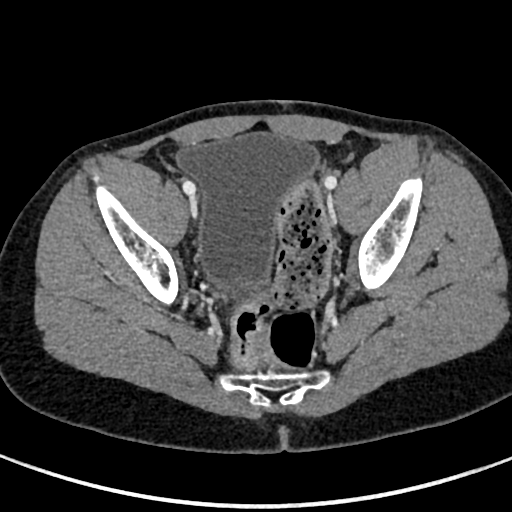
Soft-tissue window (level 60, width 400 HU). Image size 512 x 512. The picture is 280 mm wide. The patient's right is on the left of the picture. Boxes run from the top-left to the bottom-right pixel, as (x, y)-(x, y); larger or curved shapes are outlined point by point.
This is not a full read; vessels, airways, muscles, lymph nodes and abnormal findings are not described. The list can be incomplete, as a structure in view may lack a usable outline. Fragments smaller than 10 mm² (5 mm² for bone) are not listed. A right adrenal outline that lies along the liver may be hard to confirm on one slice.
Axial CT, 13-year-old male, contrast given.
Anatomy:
The bladder is at outline (255, 131) (304, 142) (317, 149) (319, 159) (313, 172) (290, 187) (279, 204) (268, 282) (253, 288) (214, 285) (206, 279) (197, 254) (202, 192) (197, 181) (177, 165) (176, 153) (194, 144). Large bowel at outline (311, 177) (320, 186) (333, 238) (328, 292) (311, 309) (271, 312) (262, 330) (262, 350) (267, 366) (258, 371) (236, 370) (230, 365) (228, 349) (232, 310) (243, 294) (265, 290) (272, 284) (280, 209) (289, 191). Rectum: outline (288, 311) (307, 311) (315, 317) (318, 347) (315, 363) (310, 370) (285, 371) (276, 369) (268, 362) (266, 357) (264, 334) (268, 320) (277, 312). The bone is at outline (100, 186) (105, 188) (133, 220) (171, 256) (176, 269) (178, 288) (170, 303) (159, 300) (148, 290) (118, 249) (97, 202) (96, 190); outline (316, 371) (326, 372) (329, 377) (328, 381) (318, 389) (313, 387) (308, 388) (303, 393) (302, 398) (296, 403) (283, 404) (280, 401) (280, 399) (286, 393) (283, 389) (274, 390) (255, 387) (253, 389) (257, 393) (261, 393) (268, 400) (268, 405) (259, 405) (250, 401) (251, 394) (249, 392) (242, 389) (226, 390) (220, 381) (221, 376) (230, 374) (238, 376) (251, 376) (259, 373) (267, 376) (295, 375) with a hole (324, 374) (326, 377) (320, 383) (314, 386) (306, 386) (301, 381) (303, 377) (308, 378) (315, 375) (320, 378) with a hole (238, 377) (242, 379) (294, 377) (298, 380) (297, 382) (300, 385) (300, 388) (296, 389) (295, 384) (291, 381) (280, 388) (273, 388) (265, 385) (262, 386) (259, 384) (251, 384) (248, 388) (246, 388) (243, 386) (234, 386) (229, 383) (231, 379) (236, 379); outline (418, 178) (422, 184) (421, 195) (415, 223) (405, 251) (382, 284) (376, 288) (367, 288) (359, 273) (358, 253) (361, 241) (391, 203) (400, 186) (406, 180). Body surface (skin) at outline (269, 98) (278, 101) (309, 100) (391, 119) (432, 124) (454, 136) (510, 184) (510, 401) (446, 427) (338, 449) (265, 457) (194, 455) (123, 443) (91, 431) (61, 425) (27, 407) (1, 384) (0, 378) (1, 240) (26, 203) (67, 156) (86, 144) (200, 106).